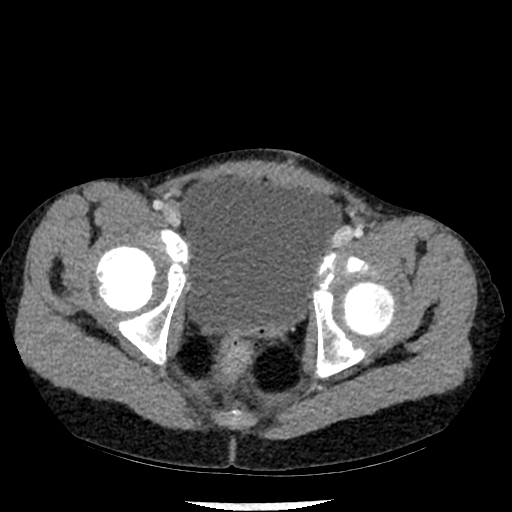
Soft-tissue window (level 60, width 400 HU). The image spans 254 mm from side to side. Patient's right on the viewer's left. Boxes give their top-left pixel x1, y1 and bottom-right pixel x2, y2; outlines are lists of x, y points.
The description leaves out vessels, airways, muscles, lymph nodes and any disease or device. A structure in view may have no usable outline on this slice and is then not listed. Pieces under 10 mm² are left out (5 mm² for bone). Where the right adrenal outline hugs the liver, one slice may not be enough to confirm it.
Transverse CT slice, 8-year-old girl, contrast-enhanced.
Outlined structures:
| Structure | Location |
|---|---|
| Urinary bladder | outline [227, 178, 265, 182, 282, 190, 308, 190, 332, 198, 342, 207, 343, 217, 317, 264, 307, 307, 300, 319, 213, 327, 189, 316, 191, 247, 182, 220, 182, 197, 197, 182] |
| Rectum | outline [230, 334, 237, 334, 248, 339, 251, 342, 253, 351, 243, 377, 236, 385, 226, 389, 216, 383, 214, 379, 214, 372, 220, 342, 224, 337] |
| Uterus and cervix | outline [272, 324, 289, 325, 290, 329, 282, 337, 270, 340, 254, 339, 243, 335, 238, 331, 238, 329, 240, 328] |
| Right femoral head | outline [119, 246, 133, 247, 143, 251, 151, 260, 155, 270, 150, 283, 152, 294, 142, 306, 129, 311, 114, 309, 103, 300, 96, 277, 96, 267, 102, 255] |
| Left femoral head | outline [359, 282, 382, 284, 392, 295, 392, 318, 388, 327, 380, 336, 371, 337, 357, 334, 346, 323, 344, 316, 345, 297, 347, 292] |
| Other bones | outline [163, 230, 172, 231, 185, 243, 187, 260, 185, 263, 182, 261, 177, 263, 182, 269, 185, 281, 170, 318, 165, 344, 165, 359, 162, 363, 157, 363, 131, 342, 120, 331, 118, 325, 121, 321, 133, 319, 151, 311, 166, 296, 168, 273, 174, 262, 161, 239]; outline [329, 273, 333, 274, 333, 278, 326, 290, 332, 296, 332, 319, 351, 342, 352, 347, 354, 349, 360, 348, 364, 352, 364, 355, 359, 361, 346, 368, 322, 377, 317, 373, 318, 328, 314, 292, 321, 288, 320, 284, 323, 283]; x1=319 y1=253 x2=335 y2=273; x1=346 y1=257 x2=367 y2=272 |
| Skin surface | outline [251, 148, 285, 149, 303, 154, 388, 202, 441, 222, 465, 239, 485, 263, 502, 303, 497, 337, 469, 395, 452, 418, 433, 435, 385, 455, 328, 467, 277, 472, 182, 467, 123, 455, 83, 440, 64, 424, 40, 392, 20, 354, 1, 300, 1, 250, 23, 220, 50, 197, 84, 182, 150, 174, 212, 154] |